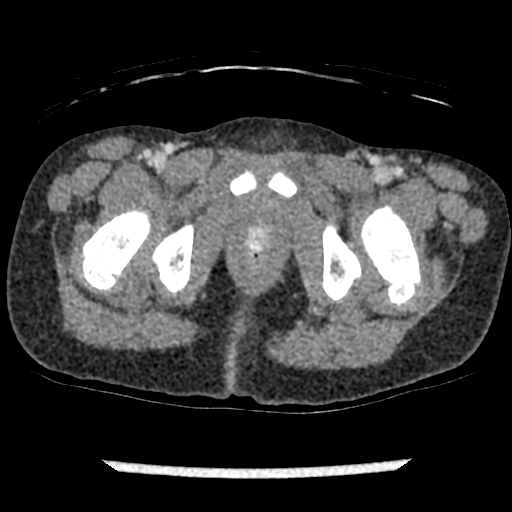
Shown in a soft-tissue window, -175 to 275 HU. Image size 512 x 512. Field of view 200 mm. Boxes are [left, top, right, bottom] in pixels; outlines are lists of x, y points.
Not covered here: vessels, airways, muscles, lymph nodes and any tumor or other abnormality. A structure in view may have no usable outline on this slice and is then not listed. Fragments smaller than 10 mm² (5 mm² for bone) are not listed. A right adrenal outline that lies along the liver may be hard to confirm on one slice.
Axial CT, 4-year-old girl, with intravenous contrast.
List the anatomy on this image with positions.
The rectum is at outline 255,216 265,217 272,222 276,232 277,244 271,267 263,277 253,281 245,277 240,268 236,253 236,237 241,225. Right proximal femur: outline 129,212 140,212 146,217 147,232 129,260 117,273 112,274 114,283 106,288 98,288 90,283 84,274 83,247 107,223. The left proximal femur is at outline 383,207 391,209 404,224 413,244 417,261 419,281 413,285 412,295 400,302 393,302 390,299 389,289 392,283 377,268 362,238 362,228 366,220. Other bones: outline 186,226 189,226 193,231 189,277 183,287 177,291 171,291 165,286 160,278 158,267 153,259 153,254 157,246 165,238; [230, 172, 255, 194]; [269, 173, 295, 196]; outline 330,226 355,255 360,266 360,274 352,282 347,292 338,299 329,296 323,287 324,250 322,237 326,228. Outer skin contour at outline 244,117 298,120 366,144 444,154 475,166 494,181 510,205 510,209 506,209 511,239 510,271 483,339 463,363 440,375 362,399 318,406 275,406 258,403 250,396 231,394 224,400 212,400 200,394 174,397 77,379 52,371 29,355 18,340 9,318 7,258 24,196 45,159 69,140 105,128 144,125 196,130.